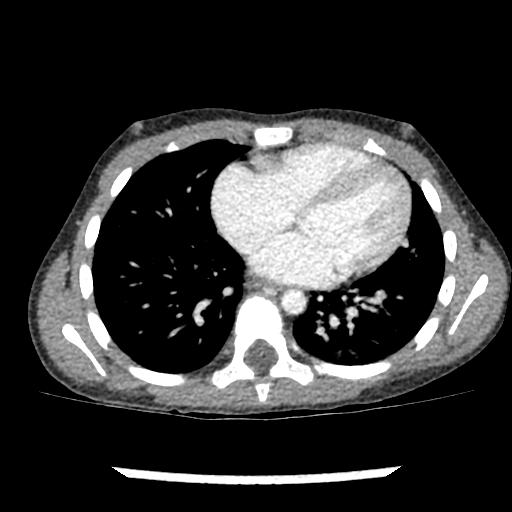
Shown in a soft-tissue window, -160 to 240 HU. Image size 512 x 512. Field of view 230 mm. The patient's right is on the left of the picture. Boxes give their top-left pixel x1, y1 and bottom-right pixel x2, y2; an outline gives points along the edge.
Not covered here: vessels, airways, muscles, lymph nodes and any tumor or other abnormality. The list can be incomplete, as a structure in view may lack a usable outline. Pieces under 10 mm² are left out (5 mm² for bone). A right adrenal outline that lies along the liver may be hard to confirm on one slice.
Pediatric CT, axial slice, 5 y, girl, IV contrast given.
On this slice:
[{"structure": "spinal canal", "location": ["x1=244 y1=339 x2=277 y2=374"]},
{"structure": "right lung", "location": ["outline [209, 140, 222, 140, 246, 149, 217, 172, 209, 190, 209, 217, 215, 233, 242, 262, 242, 267, 237, 270, 240, 290, 237, 293, 236, 284, 228, 282, 219, 292, 217, 320, 224, 317, 222, 313, 228, 300, 230, 305, 225, 311, 232, 321, 215, 354, 198, 367, 159, 371, 143, 365, 127, 353, 110, 334, 100, 314, 92, 272, 96, 243, 104, 219, 138, 171, 159, 156, 181, 152] with a hole [164, 194, 172, 203, 173, 221, 167, 217, 163, 220, 153, 212, 155, 207, 163, 210] with a hole [166, 252, 173, 257, 180, 255, 176, 260, 176, 272, 171, 268] with a hole [206, 295, 216, 301, 203, 313, 206, 317, 204, 326, 191, 326, 166, 341, 164, 336, 186, 320, 193, 305]"]},
{"structure": "left lung", "location": ["outline [415, 188, 421, 191, 441, 235, 443, 274, 435, 300, 419, 328, 406, 341, 395, 339, 386, 345, 377, 337, 363, 337, 356, 324, 365, 315, 374, 320, 383, 313, 391, 318, 392, 313, 385, 303, 406, 297, 399, 291, 388, 290, 382, 282, 370, 290, 358, 282, 373, 274, 402, 248, 409, 254, 408, 261, 419, 255, 416, 247, 410, 244, 409, 233]"]},
{"structure": "heart", "location": ["outline [312, 142, 339, 144, 383, 160, 404, 176, 411, 200, 409, 222, 395, 250, 366, 275, 347, 285, 327, 290, 293, 286, 251, 271, 243, 257, 218, 231, 211, 212, 214, 184, 230, 163, 256, 151]"]},
{"structure": "esophagus", "location": ["x1=244 y1=277 x2=281 y2=291"]},
{"structure": "nipple region of the right breast", "location": ["x1=130 y1=122 x2=143 y2=134"]},
{"structure": "nipple region of the left breast", "location": ["x1=400 y1=123 x2=414 y2=138"]},
{"structure": "skeleton", "location": ["outline [66, 324, 73, 326, 86, 347, 105, 372, 105, 375, 102, 375, 96, 369, 92, 361, 79, 347, 65, 338, 62, 333, 62, 328]", "x1=79 y1=264 x2=92 y2=298", "x1=84 y1=215 x2=99 y2=247", "x1=88 y1=312 x2=109 y2=348", "x1=110 y1=168 x2=131 y2=196", "outline [130, 367, 137, 367, 153, 372, 180, 376, 183, 381, 179, 384, 171, 386, 152, 384, 136, 377, 130, 371]", "x1=167 y1=142 x2=177 y2=151", "outline [254, 296, 269, 300, 277, 308, 281, 322, 280, 333, 285, 340, 289, 356, 294, 361, 307, 366, 313, 375, 306, 384, 291, 377, 273, 377, 270, 374, 270, 370, 278, 361, 278, 354, 275, 348, 263, 338, 256, 338, 243, 355, 243, 362, 253, 372, 251, 379, 236, 379, 222, 388, 212, 381, 214, 374, 227, 367, 233, 359, 238, 314, 245, 301]", "x1=255 y1=127 x2=291 y2=146", "x1=256 y1=384 x2=269 y2=401", "x1=315 y1=362 x2=389 y2=379", "x1=364 y1=139 x2=384 y2=154", "x1=415 y1=318 x2=438 y2=350", "x1=421 y1=179 x2=441 y2=212", "x1=438 y1=276 x2=455 y2=305", "x1=443 y1=231 x2=456 y2=261", "outline [483, 274, 486, 275, 488, 279, 484, 291, 474, 298, 466, 308, 456, 328, 451, 334, 449, 332, 450, 328, 462, 309, 475, 283]"]},
{"structure": "outer skin contour", "location": ["outline [202, 108, 256, 113, 346, 109, 397, 120, 415, 129, 438, 154, 510, 255, 510, 302, 488, 344, 459, 367, 413, 391, 374, 403, 326, 410, 246, 417, 158, 413, 95, 403, 59, 383, 42, 363, 28, 321, 32, 284, 46, 253, 99, 158, 135, 120, 139, 122]"]}]